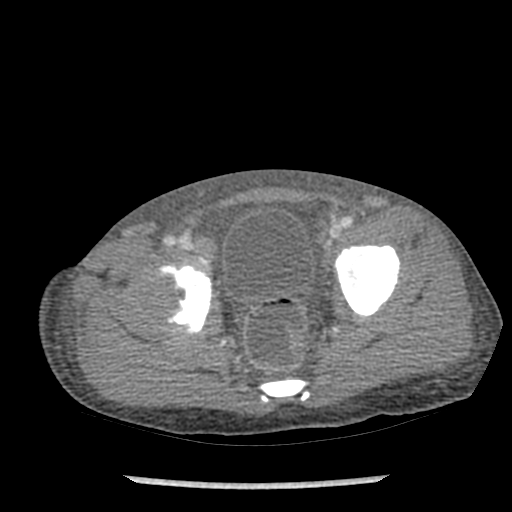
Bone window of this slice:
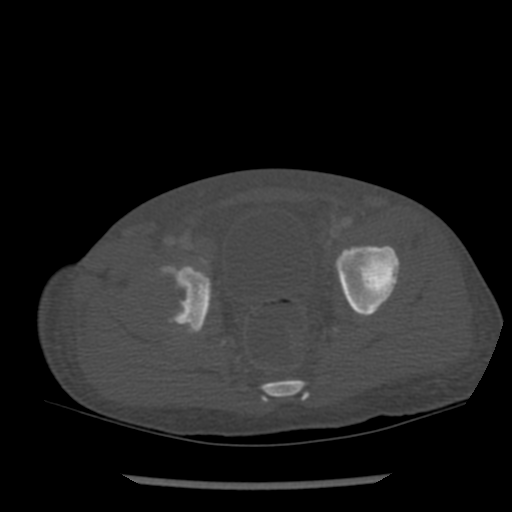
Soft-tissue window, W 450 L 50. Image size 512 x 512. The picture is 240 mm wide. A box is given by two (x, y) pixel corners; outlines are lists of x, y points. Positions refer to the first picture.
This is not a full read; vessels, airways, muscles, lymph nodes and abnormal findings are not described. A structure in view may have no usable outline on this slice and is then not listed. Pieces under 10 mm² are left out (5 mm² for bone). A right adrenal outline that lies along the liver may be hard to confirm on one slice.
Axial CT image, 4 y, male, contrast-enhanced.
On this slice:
[{"structure": "bladder", "location": ["outline (271, 207) (288, 210) (307, 233) (313, 255) (313, 282) (305, 292) (284, 292) (264, 301) (239, 299) (231, 295) (225, 286) (224, 241) (239, 217)"]},
{"structure": "rectum", "location": ["outline (277, 299) (292, 300) (305, 307) (308, 351) (302, 364) (292, 371) (267, 371) (258, 368) (249, 358) (244, 344) (246, 322) (251, 311) (258, 304)"]},
{"structure": "bone", "location": ["outline (185, 265) (203, 272) (209, 278) (211, 284) (210, 305) (203, 325) (197, 332) (188, 331) (189, 327) (186, 324) (169, 321) (180, 310) (181, 306) (179, 302) (185, 298) (185, 290) (182, 287) (177, 286) (176, 280) (171, 273) (163, 272) (161, 268) (164, 266) (173, 266) (178, 270)", "(260, 379)-(305, 397)", "(262, 396)-(267, 401)", "(301, 392)-(309, 400)", "outline (367, 245) (379, 247) (388, 245) (393, 248) (399, 261) (399, 269) (397, 282) (388, 298) (373, 313) (364, 316) (356, 313) (345, 298) (335, 262) (342, 250) (352, 246)"]},
{"structure": "body surface (skin)", "location": ["outline (255, 169) (315, 171) (379, 186) (423, 206) (452, 231) (480, 273) (499, 312) (495, 344) (481, 375) (466, 396) (436, 409) (378, 417) (344, 427) (222, 437) (171, 435) (126, 425) (82, 405) (62, 387) (46, 360) (38, 327) (40, 301) (52, 278) (83, 256) (116, 222) (145, 202) (199, 180)"]}]